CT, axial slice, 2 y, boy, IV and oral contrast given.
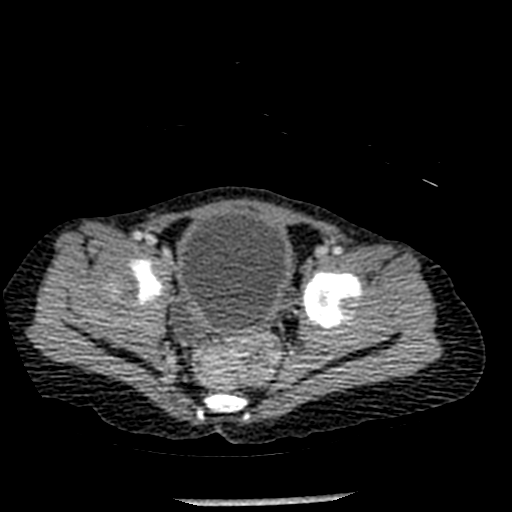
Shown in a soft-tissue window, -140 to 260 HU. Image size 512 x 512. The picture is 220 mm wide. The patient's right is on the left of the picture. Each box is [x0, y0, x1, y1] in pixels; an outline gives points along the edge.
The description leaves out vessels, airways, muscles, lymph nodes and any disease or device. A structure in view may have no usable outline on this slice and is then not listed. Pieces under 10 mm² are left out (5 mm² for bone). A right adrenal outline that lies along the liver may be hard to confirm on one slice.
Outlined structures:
Bladder at outline 221,207 244,207 267,214 282,223 289,236 293,267 287,291 271,323 256,334 221,335 207,330 190,307 178,281 176,256 182,236 199,214. Rectum at outline 266,331 276,335 283,352 279,367 267,384 215,389 201,384 196,379 191,353 206,337 255,336. Upper right femur: [101, 273, 124, 299]. Remaining bones: outline 136,260 149,261 151,272 161,285 159,294 154,295 151,299 147,299 143,303 140,303 140,299 138,297 140,292 139,281 131,265; [198, 410, 203, 418]; [205, 394, 246, 411]; outline 320,272 351,274 357,279 361,291 361,299 354,314 345,321 330,327 324,327 310,319 304,305 306,286. Body surface (skin): outline 220,186 260,188 320,206 404,243 435,262 453,283 481,333 484,362 473,387 461,398 430,410 259,445 237,444 214,437 175,440 131,433 114,427 87,409 44,393 23,361 2,302 7,282 31,248 50,230 73,219 122,213.